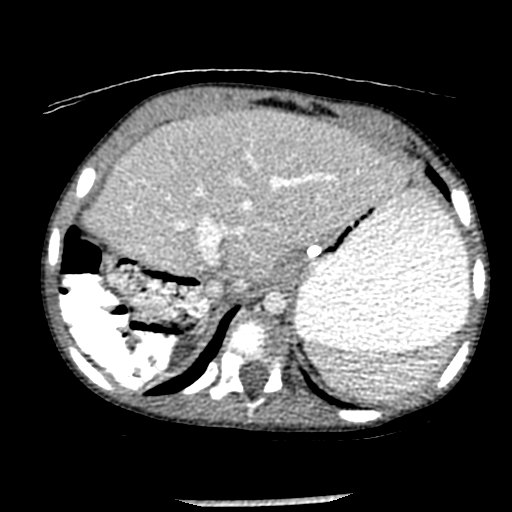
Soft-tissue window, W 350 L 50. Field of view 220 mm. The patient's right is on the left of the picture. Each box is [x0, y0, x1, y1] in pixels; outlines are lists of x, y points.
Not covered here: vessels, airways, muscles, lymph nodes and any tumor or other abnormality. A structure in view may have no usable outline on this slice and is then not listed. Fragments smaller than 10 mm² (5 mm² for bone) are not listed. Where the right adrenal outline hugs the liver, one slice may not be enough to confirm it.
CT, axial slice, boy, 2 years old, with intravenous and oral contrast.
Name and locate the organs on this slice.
The spinal canal is at [238, 359, 271, 393]. Right lung at outline 230,311 234,312 227,322 227,326 221,338 221,342 215,354 209,360 200,375 190,383 176,391 171,391 168,393 153,392 152,391 156,387 165,384 179,376 182,376 194,365 201,354 213,340 218,331 220,323; 2.1 cm². Liver at outline 237,109 284,112 337,126 403,160 410,165 411,175 403,187 372,201 329,234 285,254 269,274 258,279 230,280 171,269 133,255 82,225 82,211 95,201 114,162 142,136 172,120; 69.7 cm². Spleen: outline 454,339 458,343 454,353 423,388 405,398 388,402 355,401 336,393 322,380 303,349 303,344 308,343 341,352 387,356 427,350; 10.8 cm². The stomach is at outline 416,185 425,186 437,196 465,240 471,290 471,311 465,328 436,345 400,353 350,351 299,338 293,326 292,308 303,274 305,249 330,236 372,204; 42.4 cm². Large intestine: outline 73,221 86,232 140,260 206,280 203,287 208,300 206,312 175,342 169,353 169,367 136,392 122,389 85,358 60,312 56,292 60,238 63,229; 29.3 cm². Right adrenal gland: [188, 312, 210, 335]. The right kidney is at [170, 335, 199, 364]. Bones: [48, 229, 59, 264]; outline 70,348 74,348 104,378 110,385 111,389 106,389 91,380 75,362 70,352; [76, 168, 95, 197]; [184, 362, 217, 393]; outline 254,319 272,323 276,327 279,335 278,343 272,350 261,352 258,357 255,353 249,353 247,355 245,352 240,352 235,347 231,347 229,351 240,356 243,360 238,367 237,376 242,390 228,391 219,399 213,398 210,390 220,383 222,377 222,357 229,348 233,333 240,325 247,324; [246, 398, 263, 412]; [264, 363, 281, 392]; [340, 410, 379, 422]; outline 466,342 467,353 465,355 465,359 452,378 446,384 439,387 438,383 440,381 442,374 460,348; [452, 190, 470, 225]; [473, 260, 484, 298]. Skin surface at outline 204,80 274,84 383,106 423,131 458,171 472,196 483,231 490,267 490,290 485,320 473,356 456,384 438,401 385,425 352,432 292,434 198,427 155,419 117,406 89,389 65,363 50,333 41,292 44,241 55,204 87,153 134,105 160,90.